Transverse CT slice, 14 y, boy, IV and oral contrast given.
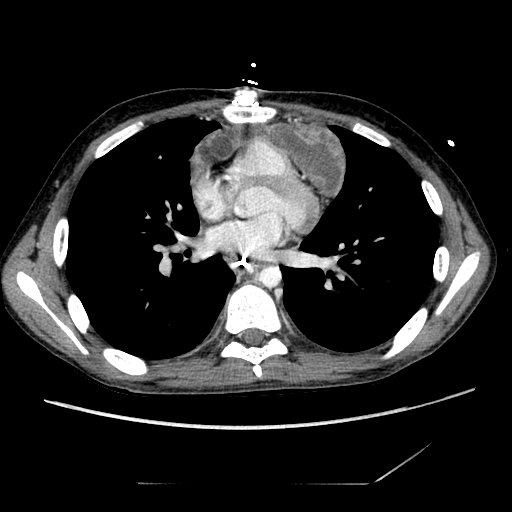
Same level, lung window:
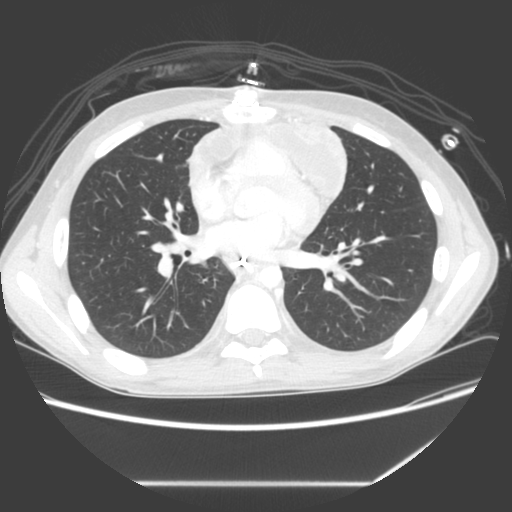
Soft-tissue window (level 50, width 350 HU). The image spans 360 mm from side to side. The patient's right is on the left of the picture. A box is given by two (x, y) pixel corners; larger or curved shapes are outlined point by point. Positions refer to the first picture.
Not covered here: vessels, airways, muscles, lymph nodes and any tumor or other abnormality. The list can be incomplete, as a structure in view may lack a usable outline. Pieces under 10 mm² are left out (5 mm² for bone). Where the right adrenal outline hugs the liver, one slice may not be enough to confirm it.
Structures:
| Organ or tissue | Where |
|---|---|
| Right lung | outline (177, 118) (204, 120) (217, 126) (193, 146) (186, 160) (189, 165) (187, 185) (199, 224) (197, 231) (187, 235) (173, 227) (173, 223) (176, 226) (178, 223) (172, 215) (170, 202) (164, 199) (167, 210) (163, 224) (171, 231) (174, 240) (170, 243) (158, 241) (151, 247) (161, 256) (157, 270) (168, 279) (172, 275) (175, 255) (181, 258) (180, 266) (184, 263) (203, 264) (216, 256) (235, 278) (213, 324) (198, 343) (170, 357) (143, 357) (113, 345) (92, 324) (68, 276) (68, 217) (82, 177) (98, 159) (147, 128) with a hole (177, 202) (184, 207) (180, 212) (175, 210) |
| Thymus | outline (292, 123) (325, 126) (338, 140) (344, 155) (344, 169) (341, 185) (335, 195) (321, 193) (299, 169) (290, 152) (280, 143) (265, 136) (246, 140) (224, 160) (214, 161) (197, 170) (191, 168) (191, 156) (196, 145) (216, 130) (243, 124) |
| Heart | outline (256, 138) (268, 140) (289, 156) (317, 201) (310, 229) (297, 248) (278, 263) (244, 252) (207, 249) (203, 242) (203, 220) (193, 198) (193, 182) (197, 174) (207, 172) (212, 177) (217, 176) (234, 162) (248, 142) |
| Esophagus | (228, 254)-(258, 277) |
| Spinal canal | (242, 329)-(263, 344) |
| Left lung | outline (335, 126) (388, 148) (404, 160) (417, 177) (437, 225) (431, 282) (423, 300) (390, 337) (356, 351) (331, 349) (311, 339) (296, 324) (284, 304) (282, 267) (319, 269) (325, 277) (323, 288) (328, 292) (342, 294) (335, 288) (333, 279) (340, 282) (347, 279) (360, 290) (368, 291) (340, 264) (345, 256) (358, 252) (355, 248) (360, 243) (358, 237) (350, 246) (341, 241) (337, 251) (328, 255) (301, 248) (344, 185) (346, 150) (333, 130) with a hole (379, 235) (384, 235) (386, 238) (371, 244) (370, 242) with a hole (354, 257) (362, 261) (358, 266) (348, 263) |
| Bones | outline (19, 272) (23, 272) (35, 282) (43, 302) (48, 309) (64, 325) (70, 329) (80, 344) (86, 350) (86, 353) (80, 350) (72, 339) (58, 325) (44, 308) (22, 291) (17, 282) (17, 275); (53, 219)-(67, 265); (68, 295)-(88, 332); outline (132, 125) (135, 125) (137, 129) (133, 133) (102, 155) (97, 157) (96, 156) (96, 151) (98, 147) (107, 137) (118, 130); (104, 349)-(145, 375); outline (274, 338) (280, 341) (285, 346) (286, 352) (281, 354) (272, 354) (264, 358) (258, 364) (261, 368) (261, 374) (259, 376) (256, 375) (253, 370) (255, 365) (254, 363) (243, 358) (222, 355) (222, 352) (225, 347) (232, 342) (237, 342) (245, 348) (261, 348) (267, 345) (270, 340); (224, 107)-(275, 123); (226, 285)-(279, 333); outline (358, 123) (367, 126) (374, 132) (381, 135) (389, 143) (387, 145) (380, 144) (365, 135) (356, 132) (353, 128); outline (421, 309) (424, 309) (426, 311) (426, 318) (416, 336) (401, 350) (390, 356) (386, 356) (394, 345) (394, 339) (397, 333); outline (423, 182) (429, 183) (437, 193) (442, 206) (441, 213) (436, 213) (430, 206) (422, 187); (433, 247)-(449, 280); outline (472, 254) (475, 254) (478, 258) (475, 269) (469, 278) (451, 297) (443, 309) (439, 313) (436, 313) (437, 309) (448, 292) (460, 266) (464, 260) |
| Skin surface | outline (246, 84) (266, 90) (331, 92) (352, 96) (383, 108) (416, 131) (460, 179) (489, 233) (497, 258) (489, 287) (465, 322) (440, 348) (412, 367) (378, 383) (321, 391) (284, 389) (205, 397) (152, 397) (95, 383) (43, 348) (12, 318) (1, 294) (1, 250) (60, 156) (76, 136) (103, 112) (125, 100) (161, 90) (233, 88) |